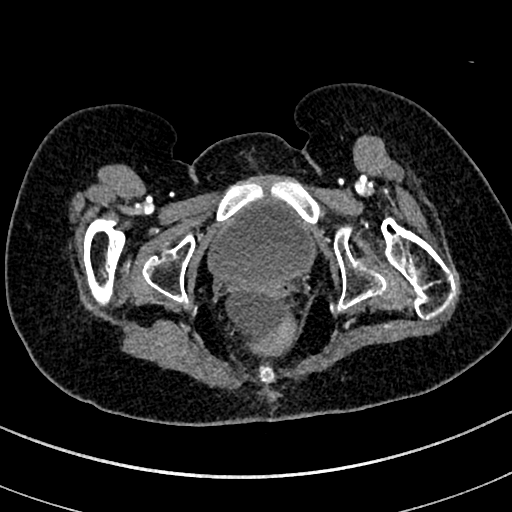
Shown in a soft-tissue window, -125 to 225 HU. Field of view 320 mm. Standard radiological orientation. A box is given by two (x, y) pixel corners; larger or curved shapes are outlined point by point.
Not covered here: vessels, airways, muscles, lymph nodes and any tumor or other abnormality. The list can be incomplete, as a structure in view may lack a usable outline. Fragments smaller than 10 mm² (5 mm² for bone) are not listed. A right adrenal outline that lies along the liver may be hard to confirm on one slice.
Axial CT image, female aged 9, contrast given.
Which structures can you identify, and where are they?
| Organ or tissue | Where |
|---|---|
| Urinary bladder | outline (265, 198) (288, 204) (307, 228) (315, 250) (310, 268) (280, 285) (232, 284) (217, 278) (207, 264) (212, 240) (238, 211) |
| Rectum | outline (288, 313) (290, 313) (294, 317) (297, 325) (295, 339) (290, 348) (285, 353) (277, 356) (265, 356) (255, 354) (250, 348) (250, 344) (262, 340) (272, 333) (279, 326) (284, 317) |
| Uterus and cervix | (264, 284)-(289, 297) |
| Right proximal femur | outline (96, 219) (113, 221) (115, 227) (123, 232) (125, 236) (125, 243) (117, 261) (111, 292) (107, 302) (104, 304) (98, 303) (93, 297) (84, 264) (85, 233) (89, 225) |
| Left proximal femur | outline (387, 217) (392, 217) (401, 227) (424, 240) (445, 263) (453, 276) (454, 297) (435, 319) (424, 320) (416, 313) (413, 306) (416, 298) (414, 288) (386, 257) (386, 242) (380, 225) |
| Other bones | outline (187, 235) (190, 235) (193, 238) (195, 245) (183, 273) (183, 290) (187, 300) (178, 301) (148, 283) (144, 277) (143, 269) (149, 259) (154, 256) (159, 259) (169, 253); outline (249, 184) (254, 184) (258, 186) (261, 189) (261, 195) (246, 202) (225, 219) (219, 220) (217, 218) (218, 209) (220, 203) (226, 194) (236, 186) (245, 186); outline (283, 182) (286, 184) (292, 183) (299, 185) (316, 201) (319, 207) (319, 213) (318, 218) (315, 222) (312, 223) (306, 221) (291, 204) (272, 191) (272, 188); outline (341, 223) (349, 225) (350, 229) (347, 246) (353, 259) (360, 261) (373, 274) (381, 276) (385, 281) (385, 288) (380, 295) (368, 296) (346, 307) (338, 308) (342, 295) (343, 279) (334, 243) (336, 240) (336, 226) |
| Skin surface | outline (343, 82) (378, 86) (424, 108) (465, 150) (510, 214) (509, 335) (468, 370) (424, 395) (354, 413) (268, 424) (182, 427) (129, 419) (70, 397) (42, 373) (12, 323) (1, 279) (1, 260) (24, 174) (39, 144) (58, 122) (90, 106) (109, 103) (137, 106) (159, 115) (171, 125) (178, 155) (190, 160) (220, 140) (245, 133) (265, 132) (293, 144) (300, 142) (302, 134) (295, 120) (300, 100) (316, 88) |